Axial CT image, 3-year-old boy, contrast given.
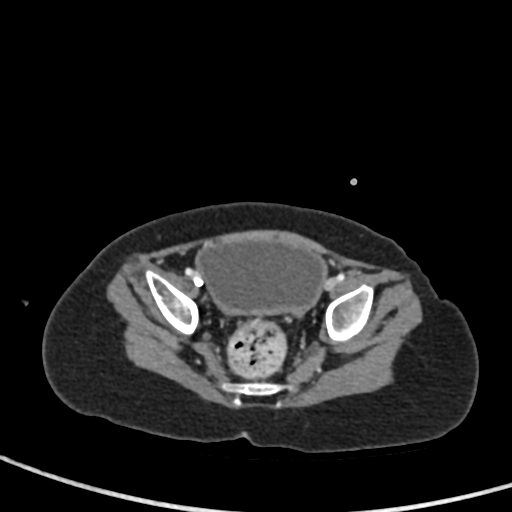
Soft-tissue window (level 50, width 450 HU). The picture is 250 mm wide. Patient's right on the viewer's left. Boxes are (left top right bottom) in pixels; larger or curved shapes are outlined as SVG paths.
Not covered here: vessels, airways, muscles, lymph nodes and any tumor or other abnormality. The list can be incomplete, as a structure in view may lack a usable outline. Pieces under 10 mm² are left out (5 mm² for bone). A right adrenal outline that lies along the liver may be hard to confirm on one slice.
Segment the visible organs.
The urinary bladder is at outline M250 235L292 240L314 251L325 261L326 276L311 308L276 314L229 315L218 306L196 264V256L202 249L223 240Z. The rectum is at outline M264 320L275 324L283 333L286 340L285 356L277 369L266 377L255 379L241 377L234 373L228 365V342L244 324Z. Bones: outline M148 271L164 279L195 304L198 312V320L191 333L186 334L180 331L163 315L150 289L146 277V273Z; (222 383 282 394); (234 399 239 405); (275 402 281 407); (325 285 373 340). Skin surface: outline M237 201L275 202L330 212L363 224L396 243L432 285L459 309L471 330L477 350L478 379L471 407L460 423L435 439L411 445L341 453H303L243 441L200 443L157 437L84 415L65 404L46 377L42 340L53 307L73 280L104 247L137 226L175 212Z.